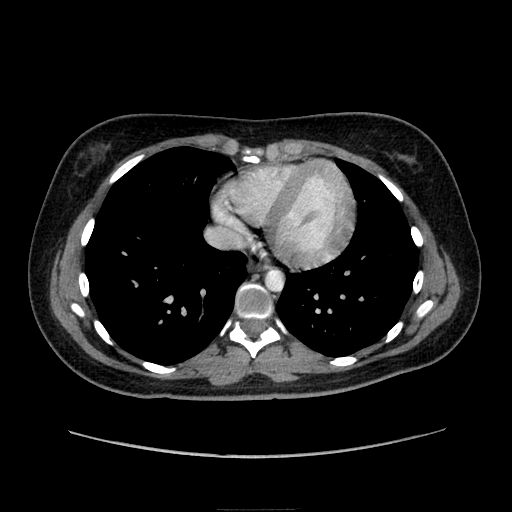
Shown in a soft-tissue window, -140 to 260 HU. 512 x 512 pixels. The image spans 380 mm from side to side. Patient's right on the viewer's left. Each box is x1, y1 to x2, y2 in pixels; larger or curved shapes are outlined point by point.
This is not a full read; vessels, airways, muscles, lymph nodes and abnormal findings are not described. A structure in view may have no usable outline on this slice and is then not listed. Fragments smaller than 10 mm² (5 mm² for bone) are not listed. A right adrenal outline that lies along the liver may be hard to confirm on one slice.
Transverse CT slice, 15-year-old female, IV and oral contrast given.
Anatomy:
[{"structure": "spinal canal", "location": ["outline [248, 319, 258, 319, 265, 323, 263, 330, 257, 336, 250, 335, 242, 329, 242, 323]"]},
{"structure": "right lung", "location": ["outline [181, 146, 220, 154, 233, 165, 218, 175, 211, 186, 207, 196, 207, 219, 201, 235, 216, 250, 240, 252, 245, 257, 245, 277, 235, 290, 233, 307, 218, 333, 194, 355, 164, 364, 127, 351, 100, 320, 86, 274, 86, 246, 94, 231, 96, 217, 113, 185, 141, 162, 159, 152] with a hole [131, 278, 140, 283, 136, 288, 129, 280] with a hole [202, 287, 206, 289, 204, 314, 198, 323, 201, 308, 199, 290] with a hole [170, 293, 174, 301, 169, 305, 163, 304, 161, 300] with a hole [183, 305, 188, 311, 185, 317, 179, 312]"]},
{"structure": "left lung", "location": ["outline [339, 160, 354, 164, 374, 176, 398, 202, 417, 249, 417, 269, 399, 317, 386, 332, 376, 341, 351, 353, 333, 356, 313, 349, 291, 333, 280, 318, 276, 305, 290, 274, 300, 274, 328, 264, 346, 249, 352, 239, 358, 221, 358, 201, 348, 177, 338, 166] with a hole [345, 269, 351, 270, 348, 276, 343, 274] with a hole [316, 307, 322, 310, 320, 314, 313, 311]"]},
{"structure": "heart", "location": ["outline [311, 156, 330, 159, 347, 179, 355, 199, 353, 233, 339, 253, 317, 267, 297, 271, 260, 263, 239, 249, 219, 249, 206, 241, 204, 229, 211, 222, 210, 193, 223, 174, 246, 164, 282, 164]"]},
{"structure": "esophagus", "location": ["x1=258 y1=269 x2=265 y2=279"]},
{"structure": "right breast", "location": ["outline [132, 114, 179, 116, 184, 120, 184, 128, 180, 133, 148, 143, 120, 158, 97, 185, 72, 223, 59, 226, 51, 222, 44, 214, 44, 202, 66, 150, 97, 124]"]},
{"structure": "left breast", "location": ["outline [352, 112, 398, 118, 424, 133, 449, 166, 460, 195, 457, 209, 447, 216, 427, 213, 382, 166, 327, 141, 320, 130, 322, 122, 330, 115]"]},
{"structure": "bones", "location": ["x1=72 y1=304 x2=83 y2=315", "x1=79 y1=274 x2=88 y2=295", "outline [90, 220, 93, 220, 93, 228, 91, 230, 87, 242, 82, 244, 81, 235, 86, 224]", "x1=94 y1=321 x2=111 y2=343", "outline [138, 156, 142, 157, 122, 175, 115, 180, 110, 181, 112, 175, 121, 166]", "outline [145, 362, 156, 364, 165, 368, 174, 369, 173, 371, 167, 373, 157, 373, 146, 368, 144, 366]", "outline [237, 324, 245, 334, 244, 338, 251, 342, 259, 341, 261, 339, 260, 335, 270, 328, 274, 329, 277, 332, 279, 338, 262, 346, 256, 352, 255, 356, 252, 357, 245, 346, 230, 338, 230, 332]", "outline [240, 293, 245, 293, 243, 297, 245, 300, 249, 297, 252, 297, 248, 304, 252, 306, 252, 308, 246, 313, 239, 311, 236, 304, 236, 298]", "x1=244 y1=156 x2=259 y2=162", "x1=277 y1=322 x2=284 y2=332", "outline [348, 356, 354, 358, 355, 361, 353, 363, 343, 366, 338, 366, 331, 363, 337, 358]", "outline [380, 176, 385, 178, 400, 191, 402, 195, 402, 198, 400, 200, 388, 188, 380, 178]", "x1=386 y1=323 x2=402 y2=341", "x1=411 y1=227 x2=422 y2=245", "x1=413 y1=271 x2=423 y2=292", "x1=418 y1=300 x2=432 y2=316"]},
{"structure": "skin surface", "location": ["outline [333, 112, 386, 114, 414, 125, 436, 144, 453, 174, 477, 245, 481, 284, 473, 320, 461, 340, 446, 355, 424, 367, 340, 393, 240, 401, 124, 395, 91, 383, 61, 360, 42, 334, 32, 311, 28, 260, 32, 236, 50, 182, 64, 153, 78, 136, 100, 122, 128, 114, 187, 114, 265, 120]"]}]